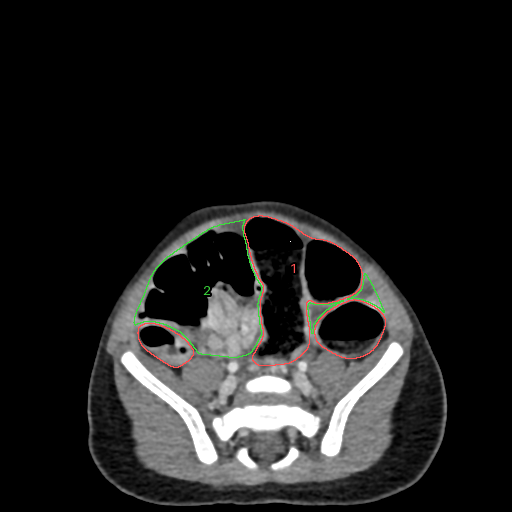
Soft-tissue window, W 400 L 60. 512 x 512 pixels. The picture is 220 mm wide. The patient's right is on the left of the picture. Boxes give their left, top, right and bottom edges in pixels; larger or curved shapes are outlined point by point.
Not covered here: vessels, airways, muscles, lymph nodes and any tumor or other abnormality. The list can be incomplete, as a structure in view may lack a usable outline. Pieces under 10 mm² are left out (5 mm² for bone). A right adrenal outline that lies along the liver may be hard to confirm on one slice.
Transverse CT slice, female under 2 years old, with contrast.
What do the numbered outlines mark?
1: large intestine
2: small intestine
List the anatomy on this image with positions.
Small intestine: outline (243, 219) (247, 254) (262, 287) (257, 304) (261, 335) (250, 353) (238, 357) (201, 354) (179, 331) (165, 324) (154, 321) (134, 324) (134, 316) (150, 276) (167, 256) (213, 226); outline (341, 300) (343, 301) (327, 309) (317, 319) (313, 325) (313, 333) (311, 333) (307, 309) (308, 303) (310, 302) (314, 304) (330, 304); outline (364, 273) (367, 275) (373, 285) (384, 312) (375, 305) (362, 299) (347, 299) (355, 295) (361, 289)
Large intestine: left=137, top=323, right=193, bottom=367; outline (258, 215) (281, 220) (312, 238) (336, 244) (356, 259) (362, 272) (360, 288) (352, 295) (328, 303) (310, 300) (306, 303) (308, 347) (295, 360) (284, 364) (258, 365) (252, 360) (263, 335) (260, 316) (263, 285) (251, 260) (244, 225) (249, 218); outline (353, 299) (366, 302) (377, 308) (385, 318) (385, 326) (373, 350) (360, 357) (345, 358) (322, 347) (316, 341) (314, 329) (318, 320) (327, 311) (338, 304)
Skeleton: outline (129, 351) (154, 377) (197, 411) (217, 456) (213, 462) (208, 464) (199, 458) (190, 431) (180, 414) (139, 381) (123, 364) (121, 358); left=213, top=405, right=319, bottom=440; left=237, top=448, right=255, bottom=468; left=246, top=376, right=290, bottom=393; left=272, top=448, right=298, bottom=469; outline (393, 342) (401, 347) (401, 355) (391, 367) (357, 399) (347, 415) (338, 452) (332, 456) (326, 455) (322, 452) (321, 445) (336, 405) (375, 367)
Outer skin contour: outline (252, 202) (291, 204) (324, 218) (371, 256) (389, 274) (411, 305) (441, 371) (447, 417) (441, 443) (431, 464) (406, 489) (358, 505) (293, 505) (281, 502) (270, 505) (159, 505) (125, 493) (96, 466) (88, 443) (88, 386) (102, 330) (118, 293) (156, 241) (181, 218) (210, 206)